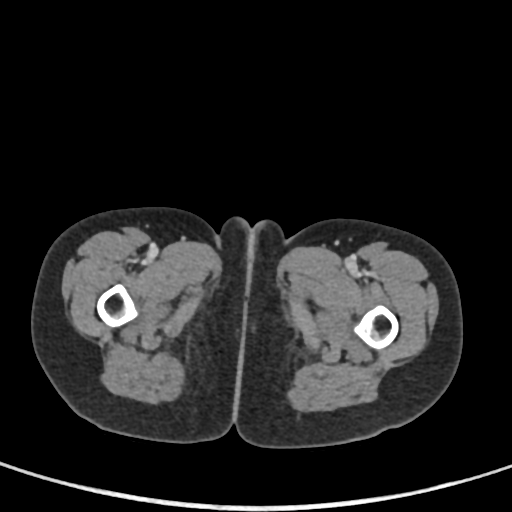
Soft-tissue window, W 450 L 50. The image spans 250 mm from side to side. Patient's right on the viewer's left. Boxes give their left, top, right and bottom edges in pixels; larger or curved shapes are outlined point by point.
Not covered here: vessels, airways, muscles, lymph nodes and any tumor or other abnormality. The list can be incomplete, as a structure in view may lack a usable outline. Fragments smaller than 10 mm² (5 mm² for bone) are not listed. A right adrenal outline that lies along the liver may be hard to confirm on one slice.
Axial CT, 5 y, female, contrast given.
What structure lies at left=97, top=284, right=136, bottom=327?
Right proximal femur.
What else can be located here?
Left proximal femur: left=354, top=305, right=397, bottom=348
Skin surface: outline (151, 206) (187, 211) (203, 219) (218, 234) (226, 221) (236, 218) (245, 219) (252, 227) (258, 221) (272, 222) (281, 228) (287, 239) (317, 222) (356, 219) (392, 226) (423, 239) (449, 265) (460, 296) (462, 348) (449, 385) (435, 403) (413, 420) (373, 437) (323, 450) (310, 446) (257, 446) (244, 440) (233, 424) (218, 438) (184, 443) (128, 436) (89, 423) (59, 395) (36, 356) (31, 334) (31, 310) (38, 273) (53, 242) (76, 222) (109, 210)